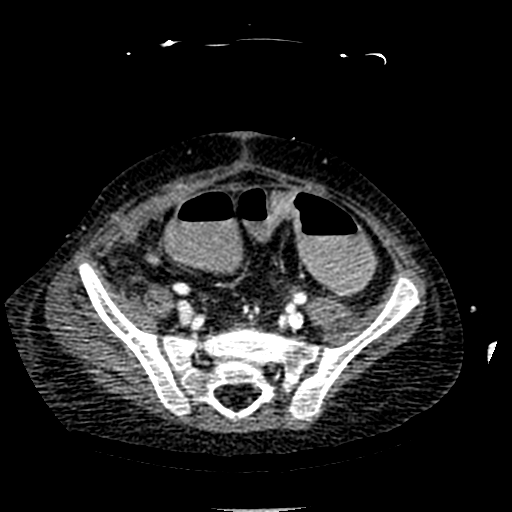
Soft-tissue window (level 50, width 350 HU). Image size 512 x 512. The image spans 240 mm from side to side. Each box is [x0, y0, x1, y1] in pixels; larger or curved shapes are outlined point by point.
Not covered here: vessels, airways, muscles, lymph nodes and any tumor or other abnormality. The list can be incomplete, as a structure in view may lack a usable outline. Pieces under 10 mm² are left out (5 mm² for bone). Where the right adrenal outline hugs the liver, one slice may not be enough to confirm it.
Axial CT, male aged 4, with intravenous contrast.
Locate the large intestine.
At [144, 252, 159, 267]; outline 254,187 269,191 302,188 320,194 347,210 362,226 375,250 376,266 368,286 357,295 346,297 316,281 302,263 295,228 288,219 278,223 266,243 254,239 240,222 243,257 237,271 228,276 185,265 159,251 157,242 173,211 184,199 206,189 221,189 236,196; 31.9 cm².
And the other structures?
- Bones: outline 83,264 92,269 118,310 140,331 155,336 159,353 167,363 175,386 189,407 187,413 181,416 176,415 163,403 134,352 100,317 80,274 80,266; outline 241,330 305,342 317,347 317,354 303,365 293,383 286,379 283,361 272,370 264,365 262,378 272,388 269,400 262,401 245,416 229,417 207,401 196,399 182,384 185,373 174,367 164,348 164,338 172,336 188,340 196,336 203,343 with a hole 195,349 203,349 212,357 213,364 207,370 193,365 191,360 with a hole 225,383 252,383 262,392 248,407 235,412 224,407 215,396 214,390; outline 401,278 410,282 417,291 417,303 349,360 329,386 318,409 313,414 305,417 294,416 290,410 293,398 302,383 318,371 325,349 344,346 364,332 383,311
- Skin surface: outline 238,130 292,138 333,153 369,179 409,218 439,262 460,306 463,358 455,381 436,403 387,432 342,445 294,453 239,456 181,453 113,441 73,429 47,403 24,363 7,313 11,295 48,259 105,186 122,171 150,154 188,138